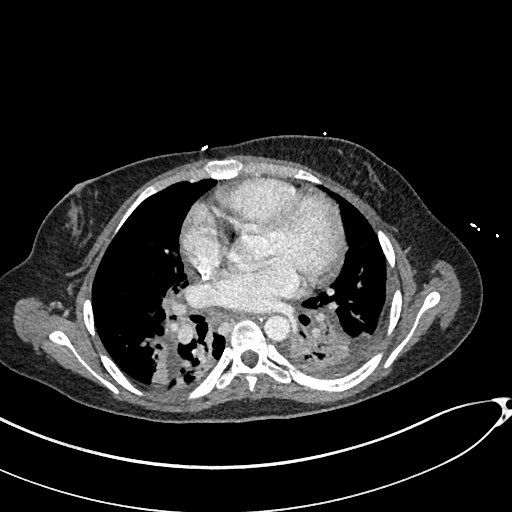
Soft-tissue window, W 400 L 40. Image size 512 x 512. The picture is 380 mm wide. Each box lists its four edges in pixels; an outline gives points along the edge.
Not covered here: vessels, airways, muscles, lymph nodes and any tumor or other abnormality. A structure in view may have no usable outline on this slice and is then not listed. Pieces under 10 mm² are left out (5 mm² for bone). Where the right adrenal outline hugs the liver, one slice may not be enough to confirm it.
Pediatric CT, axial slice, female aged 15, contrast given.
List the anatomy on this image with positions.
[{"structure": "right breast", "location": ["outline (81, 182) (86, 182) (81, 196) (83, 211) (94, 233) (92, 241) (84, 247) (77, 246) (71, 240) (66, 226) (66, 217) (72, 191) (74, 187)"]},
{"structure": "right lung", "location": ["outline (201, 180) (212, 180) (214, 184) (190, 206) (181, 223) (177, 242) (185, 283) (173, 284) (165, 291) (161, 297) (165, 314) (160, 323) (162, 331) (145, 337) (140, 343) (152, 350) (152, 372) (149, 382) (145, 383) (126, 373) (104, 346) (94, 319) (92, 284) (108, 246) (141, 203) (173, 184) (193, 184)", "left=185, top=375, right=191, bottom=380", "left=195, top=317, right=207, bottom=336", "left=212, top=335, right=224, bottom=357"]},
{"structure": "heart", "location": ["outline (254, 177) (283, 178) (310, 184) (335, 202) (344, 235) (341, 267) (321, 290) (277, 311) (195, 309) (184, 294) (190, 282) (179, 246) (184, 221) (192, 207) (220, 183)"]},
{"structure": "esophagus", "location": ["outline (234, 313) (265, 314) (267, 315) (267, 317) (260, 325) (250, 318) (233, 320)"]},
{"structure": "spinal canal", "location": ["left=241, top=350, right=258, bottom=366"]},
{"structure": "left breast", "location": ["outline (336, 148) (351, 150) (359, 154) (368, 162) (389, 191) (389, 198) (384, 204) (378, 205) (374, 203) (338, 174) (328, 159) (328, 152)"]},
{"structure": "left lung", "location": ["outline (341, 198) (367, 221) (377, 238) (385, 262) (385, 297) (377, 322) (371, 331) (363, 330) (356, 335) (351, 335) (344, 329) (337, 312) (339, 304) (332, 298) (336, 292) (332, 286) (342, 270) (349, 248) (340, 209)"]},
{"structure": "skeleton", "location": ["outline (55, 331) (61, 331) (67, 337) (75, 352) (80, 358) (95, 373) (112, 384) (117, 389) (117, 393) (111, 390) (98, 379) (79, 360) (69, 347) (52, 341) (49, 338) (49, 335)", "left=83, top=300, right=94, bottom=334", "outline (102, 356) (107, 357) (128, 382) (140, 393) (137, 394) (130, 391) (114, 379) (104, 366) (101, 359)", "outline (150, 187) (152, 187) (155, 191) (145, 197) (118, 227) (123, 217) (134, 202) (145, 190)", "outline (245, 320) (253, 322) (259, 328) (265, 344) (272, 345) (293, 367) (294, 372) (313, 378) (324, 380) (342, 378) (356, 371) (378, 354) (381, 356) (377, 365) (366, 377) (341, 391) (319, 390) (306, 386) (296, 381) (291, 374) (290, 380) (285, 383) (265, 372) (238, 372) (225, 386) (214, 385) (207, 393) (190, 397) (190, 394) (217, 365) (224, 350) (234, 348) (231, 343) (234, 327) with a hole (246, 349) (252, 349) (258, 353) (258, 362) (251, 369) (240, 359) (240, 354) with a hole (267, 355) (290, 368) (286, 378) (280, 378) (267, 367) (269, 365) (276, 367) (266, 358) with a hole (230, 359) (233, 360) (232, 370) (221, 378) (219, 375)", "left=207, top=160, right=241, bottom=179", "left=246, top=376, right=256, bottom=390", "left=296, top=170, right=318, bottom=182", "outline (379, 232) (381, 232) (389, 240) (391, 244) (394, 253) (393, 265) (390, 264) (384, 253) (378, 236)", "outline (434, 291) (437, 292) (440, 296) (438, 302) (435, 305) (426, 309) (421, 314) (417, 320) (415, 328) (409, 339) (398, 352) (391, 363) (387, 367) (385, 367) (384, 365) (391, 353) (407, 337) (414, 326) (414, 323) (423, 305) (424, 300) (430, 293)", "outline (397, 291) (401, 295) (401, 308) (397, 321) (393, 329) (389, 333) (388, 329) (390, 324) (390, 310) (394, 294)"]},
{"structure": "outer skin contour", "location": ["outline (283, 135) (330, 136) (370, 151) (405, 179) (432, 214) (465, 247) (479, 272) (481, 307) (467, 336) (447, 357) (415, 379) (354, 405) (289, 419) (226, 423) (160, 423) (108, 413) (73, 401) (0, 363) (1, 274) (25, 259) (42, 222) (71, 189) (86, 180) (147, 158)"]}]